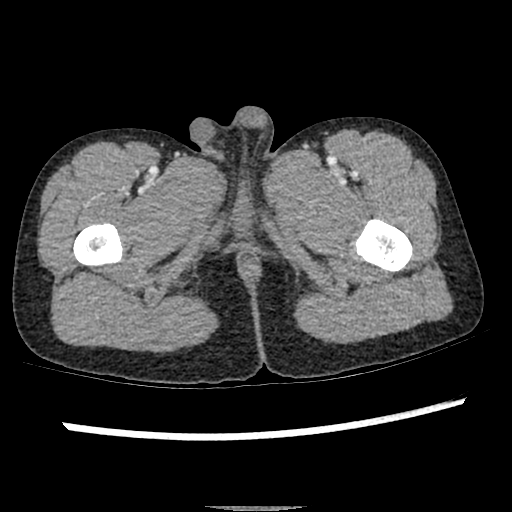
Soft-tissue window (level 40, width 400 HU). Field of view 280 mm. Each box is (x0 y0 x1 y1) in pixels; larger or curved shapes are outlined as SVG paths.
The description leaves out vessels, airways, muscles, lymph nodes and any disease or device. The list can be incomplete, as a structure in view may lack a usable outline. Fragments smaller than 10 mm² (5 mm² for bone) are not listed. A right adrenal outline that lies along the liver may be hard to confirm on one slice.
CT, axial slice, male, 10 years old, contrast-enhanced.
Structures:
Gonads (testes) at outline M198 118L208 119L212 122L215 127V132L209 141L198 142L193 141L190 138V124Z; outline M247 106H255L265 112L267 118L265 124L262 127L247 128L241 125L237 118V115L243 108Z. Bones at outline M104 223L111 224L117 230L122 246L120 259L116 262L97 265L83 264L78 261L73 252L75 239L84 228L90 225Z; outline M373 219H379L397 228L408 239L412 247V254L405 265L400 269L394 271L384 269L366 261L357 253L355 242L366 224Z. Skin surface at outline M246 104H254L262 110L281 138L322 121L355 116L392 120L417 133L430 146L445 170L477 262L483 304L474 328L458 339L417 355L336 375L294 379L261 373L241 381L187 386L85 373L51 363L35 354L16 325L12 282L24 207L38 174L50 157L70 141L99 130L140 128L180 138L189 131L188 125L196 116L223 121Z.